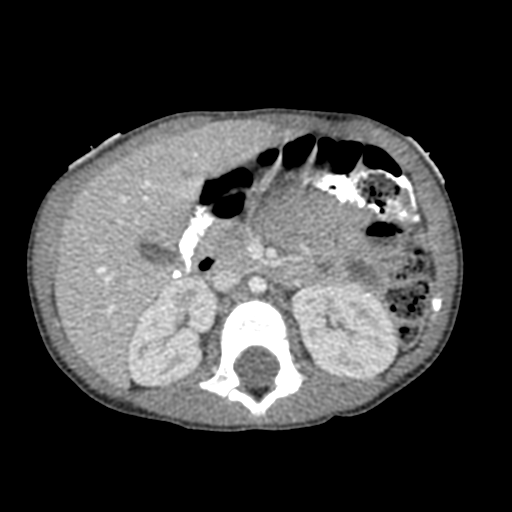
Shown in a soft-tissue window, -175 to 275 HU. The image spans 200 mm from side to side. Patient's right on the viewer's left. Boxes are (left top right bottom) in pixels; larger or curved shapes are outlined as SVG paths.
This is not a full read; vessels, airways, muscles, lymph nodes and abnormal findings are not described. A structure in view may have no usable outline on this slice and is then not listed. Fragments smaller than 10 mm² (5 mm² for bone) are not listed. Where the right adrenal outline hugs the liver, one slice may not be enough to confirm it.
Axial CT image, boy under 2 years old, with intravenous and oral contrast.
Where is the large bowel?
Outline M309 132L334 140L350 138L364 144H375L393 155L413 186L420 223L409 225L396 220L384 221L367 206L361 207L356 201L347 199L342 203L327 193L306 189L301 176L291 177L280 172L263 191L256 183L250 188L238 186L220 194L211 203L212 221L195 246L190 273L175 279L174 270L185 268L178 243L196 207L202 183L265 148L283 145Z; outline M404 240H413L425 248L428 260L425 273L431 279L423 326L416 341L406 350L401 348L393 322L381 301L385 283L377 263L378 256L383 250Z.
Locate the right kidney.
Outline M188 278L203 280L216 299L213 321L206 332L198 335L201 359L186 375L168 385L137 383L128 366L130 340L136 323L169 283Z.
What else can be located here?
- Liver: outline M238 118L307 131L278 143L266 144L249 157L204 177L174 249L147 239L136 240L134 251L139 257L155 266L171 267L173 272L170 280L142 306L130 325L124 348L129 384L124 389L119 388L76 351L66 336L58 313L55 270L72 199L83 183L144 145L208 124Z
- Gallbladder: (137 242 178 264)
- Duodenum: outline M239 189H244L249 193V208L240 220L222 229L213 239L211 251L219 263L216 272L212 276L199 275L193 270L194 256L202 237L215 220L211 208L219 198L229 192Z
- Pancreas: (213 225 252 262)
- Vertebral canal: (235 346 278 386)
- Small bowel: outline M281 176L299 180L304 192L320 194L341 206L356 204L362 211L366 208L379 222L397 223L411 229L423 227L426 238L404 237L376 253L375 268L383 285L377 296L358 279L342 284L317 282L298 289L283 287L271 280L266 272L275 266L302 264L305 255L285 253L274 244H264L246 220L253 203L252 190L255 188L264 195Z
- Left kidney: outline M353 282L381 305L397 343V353L390 364L377 375L363 379L336 375L313 363L292 307V297L306 288L326 285L341 289Z
- Bone: outline M252 300L268 303L281 316L292 363L302 377L296 391L277 398L264 413L258 415L240 401L230 400L226 395H219L200 386L201 382L215 375V369L220 365L222 330L226 319L239 304Z with a hole M249 345L266 347L280 363L275 378L276 388L259 403L235 388L239 381L233 370V362Z
- Body surface (skin): outline M255 108H292L362 116L405 135L429 156L447 189L459 229L463 258L459 307L445 345L419 376L381 403L354 415L308 427L207 431L129 415L98 402L80 389L53 360L32 310L27 284V249L34 218L44 196L74 161L112 136L182 112Z